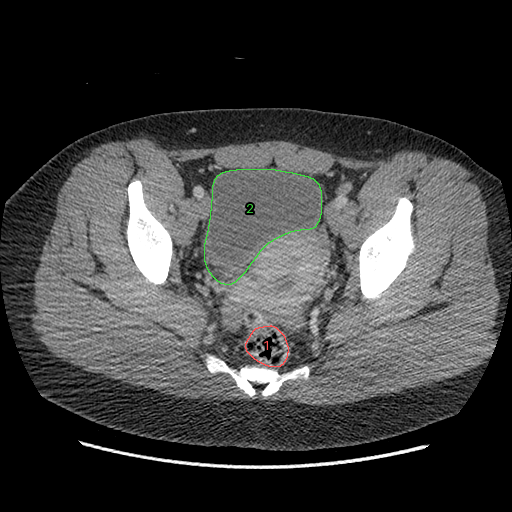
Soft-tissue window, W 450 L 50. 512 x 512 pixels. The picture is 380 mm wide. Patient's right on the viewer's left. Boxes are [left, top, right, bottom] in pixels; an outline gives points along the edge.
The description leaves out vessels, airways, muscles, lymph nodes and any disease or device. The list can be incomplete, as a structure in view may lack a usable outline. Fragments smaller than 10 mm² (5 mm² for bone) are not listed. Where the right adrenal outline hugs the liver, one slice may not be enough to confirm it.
Axial CT image, 14 y, girl, with intravenous and oral contrast.
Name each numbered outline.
1: rectum
2: urinary bladder
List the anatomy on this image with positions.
- Urinary bladder: outline 236,169 275,169 313,178 321,190 321,214 315,227 291,231 269,242 235,282 224,284 217,281 206,267 204,243 214,179 222,172
- Rectum: [245, 325, 288, 366]
- Uterus and cervix: outline 303,231 319,234 326,241 329,252 327,272 303,323 294,329 267,318 246,317 231,327 225,326 222,322 222,301 230,286 270,245 284,236
- Skeleton: outline 136,180 142,185 143,199 147,209 167,231 172,243 168,273 165,280 159,284 146,280 146,277 135,264 129,250 127,228 130,207 127,188; outline 209,356 223,362 237,375 243,368 246,367 272,370 275,371 279,376 289,374 305,366 309,371 307,377 304,377 302,373 298,373 296,375 297,377 295,378 285,379 276,391 266,396 262,392 269,384 269,382 251,381 249,379 247,381 255,391 254,394 250,396 238,386 236,381 228,372 220,370 211,372 207,366; outline 400,198 406,198 412,205 410,231 413,247 407,256 404,268 381,292 382,294 376,298 365,297 360,286 360,249 376,230 392,218
- Outer skin contour: outline 219,108 303,108 389,120 455,146 497,179 510,218 510,293 487,363 470,394 454,414 414,431 364,445 316,451 261,451 242,447 200,447 123,433 80,417 51,402 40,392 18,349 1,293 1,218 8,200 53,156 88,134 153,114